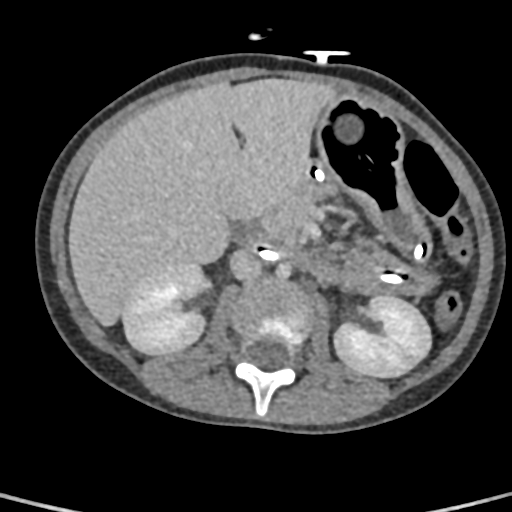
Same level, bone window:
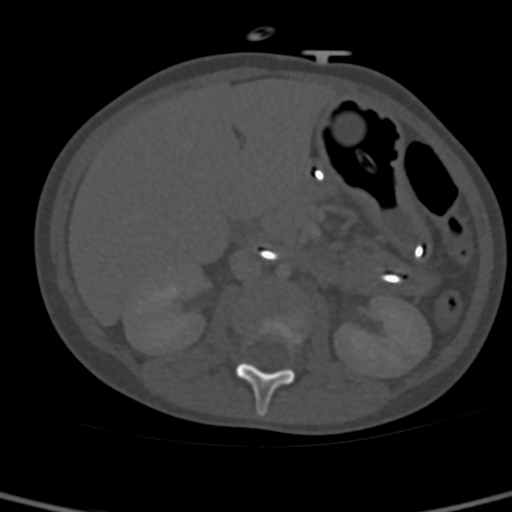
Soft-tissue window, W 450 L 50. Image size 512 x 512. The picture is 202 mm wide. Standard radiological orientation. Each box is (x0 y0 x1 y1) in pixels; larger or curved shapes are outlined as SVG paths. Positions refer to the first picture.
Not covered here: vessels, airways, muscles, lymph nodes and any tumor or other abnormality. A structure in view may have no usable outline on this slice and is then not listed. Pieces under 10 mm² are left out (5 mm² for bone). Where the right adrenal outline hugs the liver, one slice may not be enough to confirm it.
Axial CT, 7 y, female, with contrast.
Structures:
- Spinal canal: (247 340 286 370)
- Liver: outline M262 79L311 82L334 90L315 117L303 178L281 201L259 215L247 220L229 217L226 220L227 243L214 260L167 263L142 275L132 285L115 322L103 324L85 304L76 285L70 259L72 211L93 161L123 127L160 104L210 86L225 83L236 86Z
- Stomach: outline M340 97L367 102L387 113L399 125L403 181L431 237V253L427 260L418 262L405 255L376 227L366 211L327 168L318 148V128L325 108Z
- Pancreas: outline M305 182L312 185L322 195L315 203L319 210V217L315 220L304 222L299 227L292 240H283L274 236L265 226L268 216L282 203L295 187Z
- Duodenum: (249 242 284 260); outline M311 159L318 160L329 174L338 190V194L336 196H328L306 178V164Z
- Small intestine: outline M354 233L373 240L416 268L436 273L441 281L425 295L365 293L338 283H327L285 260L283 248L288 246L313 258L340 265L352 252Z
- Large intestine: outline M412 136L427 140L441 155L459 183L457 212L468 226L472 242V253L466 266L447 252L437 225L408 188L403 172V148L407 139Z; (434 289 463 331)
- Right kidney: outline M177 263H194L201 268L204 278L201 290L192 295H182L179 299L184 312L195 311L203 317L204 327L192 343L181 349L164 354H149L136 348L126 337L122 321L124 307L139 280L154 270Z
- Left kidney: outline M377 296H393L411 304L425 320L430 333V347L422 360L406 372L393 377L372 376L350 367L341 360L334 347V333L344 322H353L379 336L386 335L384 324L367 312L370 300Z
- Bones: outline M241 363L250 364L259 370L267 373H272L283 369H289L293 373V379L289 383L278 386L272 392L267 404V408L262 414L258 413L256 409V398L252 386L249 382L240 377L236 372L238 365Z; (264 321 299 342)
- Skin surface: outline M234 52H271L320 64L347 62L382 74L412 94L459 143L485 177L505 227L503 290L487 336L473 360L448 389L419 409L371 427L321 435L193 421L145 405L105 383L78 359L54 326L40 289L34 232L42 191L56 159L86 122L133 86L171 66Z